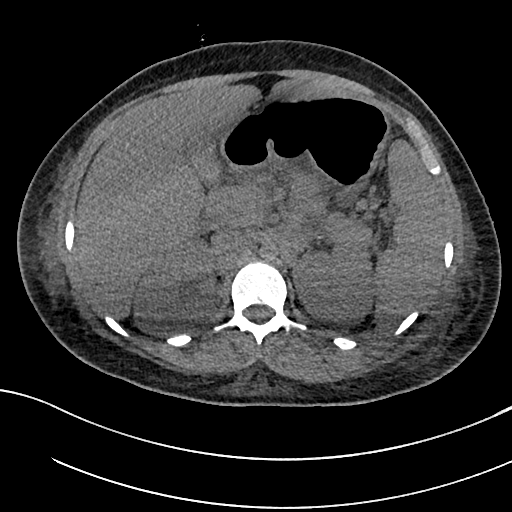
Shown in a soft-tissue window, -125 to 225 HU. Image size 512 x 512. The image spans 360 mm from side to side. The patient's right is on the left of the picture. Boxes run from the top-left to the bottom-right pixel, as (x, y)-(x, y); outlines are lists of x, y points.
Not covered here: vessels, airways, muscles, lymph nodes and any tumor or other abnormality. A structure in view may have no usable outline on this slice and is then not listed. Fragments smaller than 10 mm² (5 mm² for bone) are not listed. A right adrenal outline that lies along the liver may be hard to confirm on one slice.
CT, axial slice, 15 y, female.
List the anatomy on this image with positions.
[{"structure": "spinal canal", "location": ["(245, 304)-(274, 324)"]},
{"structure": "liver", "location": ["outline (234, 85) (254, 86) (261, 96) (235, 119) (219, 139) (209, 130) (198, 128) (191, 131) (184, 142) (191, 169) (204, 189) (203, 217) (198, 235) (159, 250) (135, 284) (129, 313) (122, 318) (113, 318) (103, 312) (88, 291) (78, 255) (78, 200) (96, 156) (118, 123) (139, 104) (171, 93)", "outline (287, 79) (301, 79) (326, 84) (357, 92) (370, 98) (365, 99) (346, 94) (324, 94) (314, 96) (268, 99) (267, 96) (272, 87) (278, 82)"], "area": "about 110.5 cm² on this slice"},
{"structure": "gallbladder", "location": ["(186, 130)-(224, 189)"], "area": "about 7.8 cm² on this slice"},
{"structure": "spleen", "location": ["outline (396, 140) (406, 141) (412, 146) (439, 189) (443, 207) (443, 269) (439, 285) (427, 306) (410, 312) (398, 325) (387, 328) (380, 326) (375, 319) (375, 272) (379, 261) (393, 248) (394, 242) (388, 159) (390, 147)"], "area": "about 44.4 cm² on this slice"},
{"structure": "stomach", "location": ["outline (324, 96) (364, 100) (382, 109) (390, 119) (376, 171) (353, 205) (339, 205) (315, 172) (238, 172) (223, 160) (220, 144) (244, 115) (258, 111) (269, 102)"], "area": "about 61.0 cm² on this slice"},
{"structure": "pancreas", "location": ["(215, 185)-(267, 225)", "(322, 213)-(371, 243)"], "area": "about 13.8 cm² on this slice"},
{"structure": "duodenum", "location": ["outline (216, 189) (213, 197) (217, 209) (224, 218) (225, 222) (213, 229) (208, 230) (205, 229) (203, 226) (206, 196) (208, 192)", "(223, 168)-(241, 185)"], "area": "about 3.7 cm² on this slice"},
{"structure": "small intestine", "location": ["(281, 174)-(330, 235)"], "area": "about 11.6 cm² on this slice"},
{"structure": "right kidney", "location": ["outline (194, 240) (209, 245) (220, 285) (219, 304) (213, 321) (200, 331) (172, 336) (157, 336) (143, 331) (135, 323) (132, 311) (141, 277) (161, 252)"], "area": "about 32.9 cm² on this slice"},
{"structure": "left kidney", "location": ["outline (344, 242) (358, 242) (367, 248) (373, 276) (371, 310) (362, 324) (349, 331) (323, 325) (311, 317) (298, 298) (292, 275) (294, 265) (304, 254) (330, 252)"], "area": "about 28.2 cm² on this slice"},
{"structure": "skeleton", "location": ["(65, 222)-(73, 249)", "(106, 317)-(126, 335)", "(168, 335)-(190, 345)", "outline (258, 262) (272, 267) (281, 276) (286, 292) (282, 307) (283, 314) (291, 322) (304, 326) (304, 329) (292, 324) (286, 328) (283, 324) (276, 330) (268, 332) (259, 343) (252, 332) (246, 329) (241, 330) (235, 324) (216, 329) (227, 324) (234, 316) (232, 284) (237, 274) (247, 265) with a hole (262, 302) (276, 311) (276, 314) (268, 322) (257, 325) (248, 321) (241, 314) (241, 311) (251, 303)", "(334, 338)-(355, 349)", "(396, 312)-(417, 333)", "outline (410, 121) (413, 121) (417, 124) (422, 131) (422, 135) (426, 141) (427, 146) (439, 168) (436, 173) (433, 173) (423, 160) (422, 154) (417, 146) (416, 137) (408, 126) (408, 123)", "(444, 243)-(453, 266)"]},
{"structure": "outer skin contour", "location": ["outline (262, 40) (299, 40) (332, 46) (362, 56) (396, 76) (439, 119) (465, 159) (487, 203) (501, 258) (501, 285) (493, 318) (477, 346) (454, 369) (424, 387) (370, 403) (328, 407) (224, 407) (169, 397) (101, 373) (81, 361) (50, 332) (26, 292) (16, 250) (18, 220) (24, 197) (38, 167) (60, 137) (109, 92) (157, 62) (203, 46)"]}]